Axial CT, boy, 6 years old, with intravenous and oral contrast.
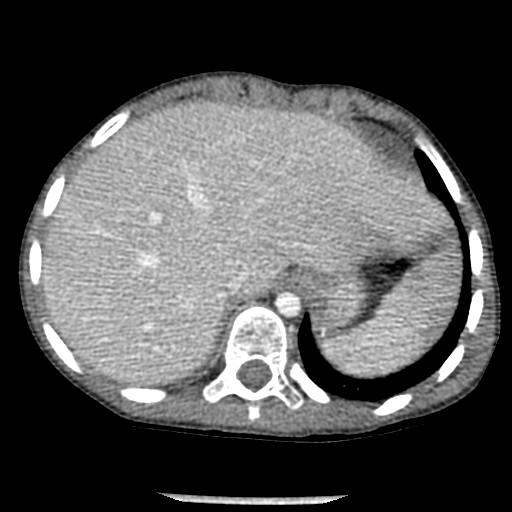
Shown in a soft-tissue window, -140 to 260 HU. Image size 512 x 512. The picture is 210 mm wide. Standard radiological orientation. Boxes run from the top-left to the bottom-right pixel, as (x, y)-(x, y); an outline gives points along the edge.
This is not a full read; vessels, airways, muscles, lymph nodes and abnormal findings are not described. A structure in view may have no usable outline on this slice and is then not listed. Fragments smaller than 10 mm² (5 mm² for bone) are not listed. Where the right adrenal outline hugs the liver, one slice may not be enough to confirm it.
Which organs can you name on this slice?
Vertebral canal, left lung, heart, esophagus, liver, spleen, stomach and large bowel.
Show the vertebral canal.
Outline (251, 359) (262, 360) (268, 365) (270, 370) (270, 377) (268, 381) (258, 388) (247, 387) (240, 381) (238, 375) (239, 369) (243, 363).
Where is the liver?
Outline (191, 102) (274, 109) (329, 120) (359, 139) (394, 173) (440, 204) (451, 218) (451, 229) (407, 253) (382, 258) (346, 272) (327, 273) (295, 261) (267, 291) (230, 299) (226, 303) (207, 357) (189, 375) (158, 385) (134, 385) (113, 379) (93, 368) (73, 350) (52, 317) (43, 281) (48, 234) (74, 176) (97, 150) (145, 116).
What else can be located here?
Left lung: outline (305, 325) (309, 335) (309, 339) (316, 352) (322, 360) (339, 376) (339, 379) (329, 386) (326, 387) (316, 382) (310, 376) (304, 363) (302, 352) (300, 349) (300, 333); outline (462, 300) (464, 302) (463, 306) (465, 308) (463, 313) (464, 319) (461, 328) (457, 334) (455, 342) (449, 353) (442, 362) (431, 372) (424, 376) (418, 376) (415, 379) (412, 379) (408, 371) (420, 362) (441, 341) (453, 322) (460, 308)
Heart: outline (360, 121) (368, 121) (376, 124) (397, 136) (413, 154) (416, 161) (416, 167) (406, 168) (400, 166) (373, 149) (360, 137) (355, 129) (356, 124)
Esophagus: (288, 270)-(310, 289)
Spleen: outline (450, 246) (457, 246) (459, 252) (458, 280) (451, 314) (441, 334) (420, 357) (386, 374) (362, 376) (347, 373) (324, 354) (320, 340) (347, 332) (371, 319) (415, 267) (430, 255)
Stomach: outline (338, 275) (355, 275) (359, 277) (366, 288) (366, 303) (358, 317) (350, 324) (338, 329) (325, 329) (318, 319) (315, 305) (308, 289) (313, 277)
Large bowel: outline (401, 256) (410, 256) (415, 261) (411, 267) (398, 278) (394, 280) (388, 280) (384, 278) (378, 271) (377, 263) (382, 260) (397, 258)
Bone: (29, 240)-(41, 284); (42, 176)-(64, 216); outline (46, 323) (51, 327) (71, 352) (80, 371) (76, 371) (69, 367) (51, 346) (44, 331) (44, 324); (91, 113)-(127, 146); (121, 388)-(164, 402); outline (255, 306) (272, 312) (283, 324) (286, 338) (283, 374) (303, 398) (303, 403) (296, 408) (289, 407) (276, 395) (250, 400) (229, 393) (214, 402) (204, 396) (204, 389) (226, 367) (225, 352) (235, 319) (245, 310) with a hole (254, 357) (265, 361) (272, 372) (270, 381) (257, 392) (245, 388) (235, 377) (239, 366); (249, 406)-(259, 419); (290, 364)-(328, 403); (374, 394)-(411, 415); outline (420, 136) (424, 136) (429, 141) (453, 176) (459, 190) (459, 201) (456, 201) (454, 199) (438, 169) (426, 152) (419, 145) (418, 138); (438, 345)-(463, 380); (467, 290)-(483, 332); (469, 230)-(483, 275)
Body surface (skin): outline (220, 70) (248, 72) (295, 83) (354, 86) (402, 106) (433, 134) (481, 208) (490, 235) (500, 295) (500, 324) (493, 349) (478, 380) (459, 400) (430, 415) (356, 435) (274, 441) (225, 433) (168, 430) (137, 423) (108, 410) (63, 376) (43, 353) (22, 308) (18, 263) (28, 217) (48, 176) (90, 129) (127, 100) (168, 80)